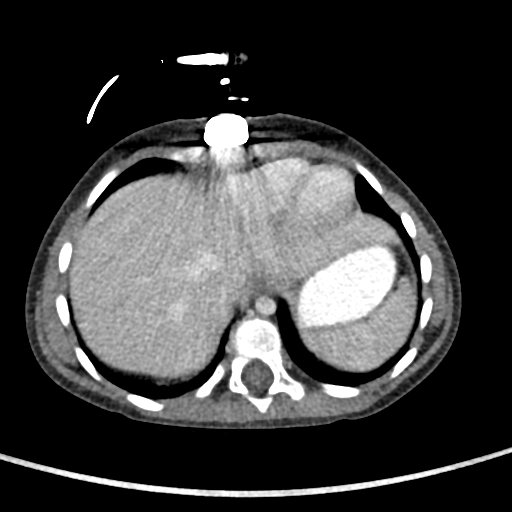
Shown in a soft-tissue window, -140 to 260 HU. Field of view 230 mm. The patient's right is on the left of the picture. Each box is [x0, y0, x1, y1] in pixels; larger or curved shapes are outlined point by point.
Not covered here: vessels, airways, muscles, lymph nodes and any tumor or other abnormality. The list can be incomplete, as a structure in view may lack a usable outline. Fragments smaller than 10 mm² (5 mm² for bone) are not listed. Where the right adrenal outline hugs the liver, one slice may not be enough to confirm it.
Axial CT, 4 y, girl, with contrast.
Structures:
Liver: outline 168,173 194,174 216,183 240,212 272,228 314,231 331,226 349,214 361,212 387,223 399,242 382,239 362,243 290,281 256,275 223,328 216,351 191,374 161,377 122,369 100,357 78,329 70,287 71,256 84,227 108,197 139,180. Right lung at outline 147,161 153,161 155,162 155,164 149,170 136,177 128,179 115,188 108,191 111,184 126,171 140,163. Heart at outline 283,156 299,156 313,164 335,163 347,169 354,182 351,208 326,225 305,229 280,227 247,214 218,179 224,173 251,170. Vertebral canal: [242, 360, 273, 394]. Esophagus at [255, 277, 279, 291]. The stomach is at outline 373,242 386,244 396,257 395,283 383,301 367,318 358,322 299,329 295,307 300,284 329,262. The spleen is at outline 403,277 411,282 414,289 415,314 403,342 380,364 367,371 347,370 321,359 307,347 302,338 302,334 306,332 346,328 368,320 393,294. The left lung is at outline 359,178 362,178 369,185 384,204 395,215 399,223 398,226 383,215 366,208 361,203 358,195. The bone is at [56, 295, 68, 325]; [58, 242, 72, 271]; outline 76,348 79,348 85,354 93,366 99,379 95,378 82,365 76,354; outline 112,171 115,172 114,177 94,201 88,206 86,204 93,189 108,173; [127, 394, 162, 411]; [187, 148, 201, 158]; [196, 366, 223, 397]; [211, 147, 240, 165]; outline 256,318 270,323 275,328 279,339 281,365 288,376 303,389 303,395 299,399 293,399 284,391 269,393 274,374 271,368 259,357 249,358 241,369 240,380 247,393 243,394 231,390 231,366 233,360 239,355 235,343 236,333 243,322; [248, 397, 271, 412]; [324, 385, 358, 397]; outline 357,165 360,165 366,169 376,179 382,189 381,193 370,184 359,171; [392, 348, 416, 377]; [401, 212, 416, 237]; [420, 254, 431, 282]; [421, 298, 432, 327]. Body surface (skin) at outline 228,112 289,114 316,120 345,132 407,185 441,230 459,276 461,307 457,330 437,366 415,387 385,408 364,417 315,427 226,432 165,429 113,413 73,395 57,384 36,359 25,321 28,280 44,234 74,186 109,148 139,130 171,120.